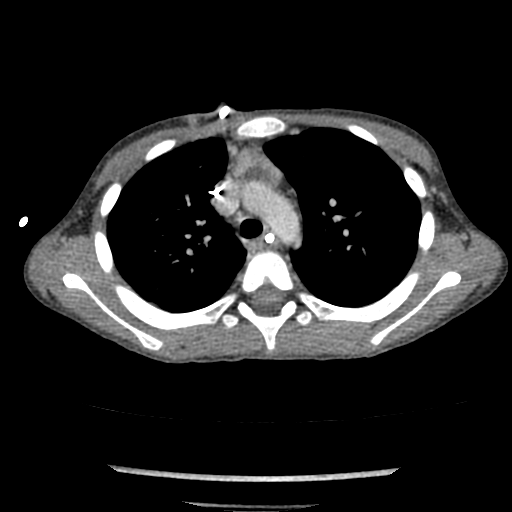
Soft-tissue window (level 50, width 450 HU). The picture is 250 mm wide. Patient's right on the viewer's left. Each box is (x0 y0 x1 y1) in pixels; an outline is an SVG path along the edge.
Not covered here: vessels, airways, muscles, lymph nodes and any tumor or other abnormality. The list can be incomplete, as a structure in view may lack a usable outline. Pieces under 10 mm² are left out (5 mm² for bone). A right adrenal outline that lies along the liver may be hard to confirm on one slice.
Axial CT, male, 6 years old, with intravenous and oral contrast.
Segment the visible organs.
| Structure | Location |
|---|---|
| Spinal canal | outline M263 285H271L282 293L283 300L281 307L277 313L272 316L266 317L256 315L253 312L250 304V296L256 289Z |
| Right lung | outline M209 138L223 141L227 163L223 175L207 191V199L245 251V258L227 288L214 301L189 311H169L144 298L122 276L108 240V218L122 190L138 171L165 154Z with a hole M207 233L212 237L208 246L198 245Z; about 38.2 cm² on this slice |
| Left lung | outline M312 128L343 130L376 146L400 170L419 203L421 218L411 264L396 285L383 296L363 305H336L318 297L306 286L292 263L291 254L302 247L304 240V219L296 190L266 154L264 146L272 140L297 136Z with a hole M335 213L347 217L334 223L331 216Z; about 44.1 cm² on this slice |
| Thymus | outline M246 144L256 145L267 156L280 173L281 178L278 182L273 180L264 171L256 167L247 169L237 175L232 174L231 169L234 160L240 150Z; about 2.4 cm² on this slice |
| Esophagus | (261 230 277 248) |
| Skeleton | outline M67 273H73L79 276L91 292L112 313L120 319L132 327L159 340L162 344L157 349H152L144 346L139 338L130 329L118 322L104 311L87 292L78 288H69L63 282L62 279Z; outline M97 233H100L105 237L111 253V265L107 271L103 269L97 259L95 251V236Z; (100 184 120 214); outline M120 287L128 289L150 305L170 314L188 313L205 308L228 296L232 295L234 298L213 323L195 324L175 329H162L150 325L134 315L122 302L117 291Z; (146 140 174 159); (224 315 237 327); outline M264 117H270L279 120L283 124V128L274 133L263 136H251L243 134L241 135L238 132L239 127L244 123L257 118Z; outline M290 301H292L295 304L294 311L277 330L274 336L275 342L272 349L268 348L266 340L260 330L238 309L239 304L242 302L256 316L277 317L281 314L282 308Z; outline M267 252L277 254L283 260L292 286L289 289H280L268 277H265L263 279V282L255 289L246 291L243 287V279L248 264L254 256L259 253L261 254Z; (297 312 311 324); outline M413 274L417 276V279L407 297L387 315L370 322L325 319L322 315L317 316L300 296L302 294L312 296L328 304L342 308H363L384 298L408 276Z; (349 126 377 143); outline M449 271H454L460 275V280L458 283L454 286L445 287L434 293L416 312L390 330L377 344H374L371 341L377 333L395 323L415 308L435 287L440 278Z; (404 168 426 196); outline M428 212L431 214L433 218L434 235L431 244L425 249L419 242V232L422 220L425 214Z |
| Outer skin contour | outline M220 106L250 111L337 108L377 114L404 124L422 136L433 149L455 199L470 220L505 253L510 261V270L482 301L448 323L410 343L357 359L167 363L113 343L41 303L26 282L24 268L28 255L67 212L111 147L154 122Z |